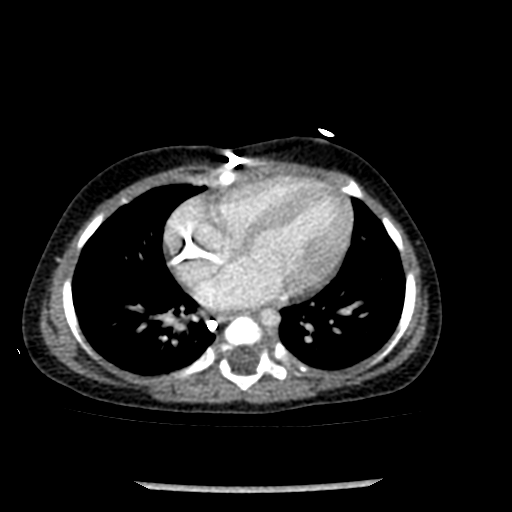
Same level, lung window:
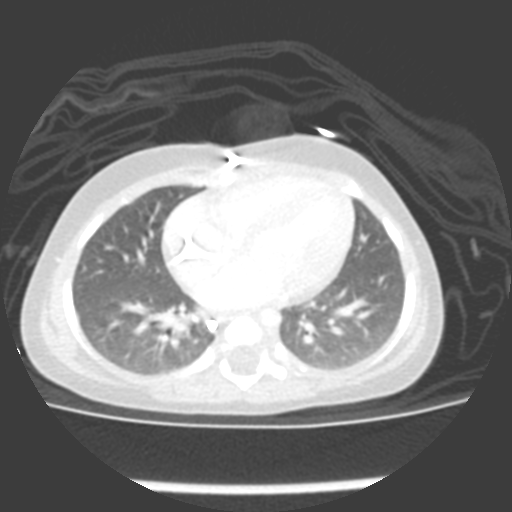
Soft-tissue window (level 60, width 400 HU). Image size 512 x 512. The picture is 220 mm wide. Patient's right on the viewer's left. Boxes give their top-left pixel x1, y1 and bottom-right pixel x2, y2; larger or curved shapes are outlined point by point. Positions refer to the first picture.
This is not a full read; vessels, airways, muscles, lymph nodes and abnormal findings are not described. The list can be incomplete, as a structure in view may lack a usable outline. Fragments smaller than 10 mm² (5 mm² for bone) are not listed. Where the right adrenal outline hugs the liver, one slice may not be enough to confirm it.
Axial CT image, girl under 2 years old, with intravenous and oral contrast.
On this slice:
Spinal canal: x1=226 y1=344 x2=259 y2=374
Right lung: outline [171, 185, 200, 189, 170, 212, 161, 234, 165, 266, 181, 290, 194, 302, 193, 310, 187, 310, 183, 303, 160, 312, 151, 312, 139, 302, 125, 303, 123, 308, 142, 316, 134, 329, 136, 334, 144, 331, 151, 322, 157, 322, 162, 332, 156, 338, 162, 347, 168, 343, 176, 348, 180, 339, 189, 334, 192, 324, 201, 323, 213, 338, 197, 357, 184, 365, 154, 373, 139, 373, 110, 361, 88, 340, 74, 306, 72, 283, 86, 243, 118, 209, 154, 188]
Left lung: outline [354, 199, 361, 201, 375, 215, 397, 249, 405, 282, 403, 304, 392, 333, 374, 352, 348, 366, 317, 367, 299, 359, 282, 342, 279, 334, 281, 311, 310, 300, 337, 274, 351, 242] with a hole [302, 322, 309, 322, 314, 327, 313, 339, 309, 343, 303, 339, 308, 332]
Heart: outline [280, 174, 322, 180, 337, 187, 347, 197, 352, 210, 352, 227, 339, 265, 319, 288, 291, 301, 239, 310, 212, 309, 200, 304, 180, 285, 166, 260, 164, 231, 169, 218, 183, 202, 199, 194]
Esophagus: x1=205 y1=313 x2=227 y2=333
Skeleton: x1=63 y1=281 x2=81 y2=341; outline [100, 215, 102, 217, 101, 221, 79, 247, 78, 242, 80, 237, 91, 222]; x1=183 y1=348 x2=214 y2=375; outline [264, 352, 267, 354, 267, 357, 271, 362, 285, 369, 286, 375, 283, 379, 274, 376, 268, 371, 265, 371, 246, 389, 242, 389, 235, 382, 227, 378, 220, 369, 221, 361, 225, 360, 229, 367, 229, 371, 234, 375, 255, 375, 257, 373, 257, 367, 260, 362, 261, 355]; x1=221 y1=172 x2=232 y2=183; x1=225 y1=316 x2=260 y2=345; x1=275 y1=343 x2=285 y2=358; x1=342 y1=181 x2=361 y2=196; x1=383 y1=218 x2=402 y2=248; outline [409, 274, 413, 276, 415, 286, 415, 299, 413, 311, 409, 322, 402, 334, 391, 348, 383, 355, 400, 330, 400, 321, 402, 318, 404, 308, 406, 284]
Outer skin contour: outline [292, 136, 330, 140, 369, 163, 397, 195, 427, 246, 440, 290, 441, 328, 431, 358, 412, 381, 393, 392, 368, 399, 274, 414, 186, 414, 97, 401, 61, 385, 37, 367, 23, 337, 26, 294, 54, 228, 70, 202, 90, 180, 112, 164, 154, 148, 207, 145, 234, 149]